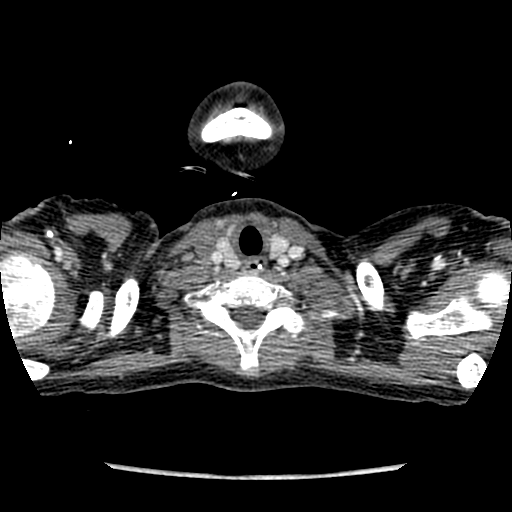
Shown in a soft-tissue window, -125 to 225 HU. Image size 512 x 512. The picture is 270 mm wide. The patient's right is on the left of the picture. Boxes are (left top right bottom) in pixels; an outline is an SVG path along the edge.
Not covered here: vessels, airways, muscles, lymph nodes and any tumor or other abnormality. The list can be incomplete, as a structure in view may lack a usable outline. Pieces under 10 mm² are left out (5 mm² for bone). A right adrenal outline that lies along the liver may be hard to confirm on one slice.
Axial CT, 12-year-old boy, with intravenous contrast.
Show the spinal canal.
Outline M243 305L255 306L260 311V318L256 322L251 324H243L239 322L235 314L236 310Z.
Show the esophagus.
At (246 256 266 272).
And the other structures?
Bones: outline M13 256L26 258L32 265L38 264L50 277L54 292L53 305L46 321L47 324L32 333L33 337L27 341H19L14 337L4 302L1 263L10 260Z; (23 360 48 379); outline M93 292L101 293L103 297V306L99 320L92 328L84 324L81 319L84 315L90 295Z; outline M130 279H132L136 283L138 288V300L135 310L125 326L119 332L112 335L110 333L112 324L111 322L116 305V294L122 285Z; outline M244 276H254L274 286H281L289 294L278 289L275 298L269 303L270 307L258 306L255 303L250 305L222 303L220 305L240 330L253 333L263 324L268 313L278 307L290 308L302 321L301 329L295 333L282 324L269 331L257 349V365L246 369L240 365L241 354L233 338L222 327L207 319L195 305L197 302L209 301L218 290L220 292L228 290L229 287H224V284Z; outline M234 108H245L258 115L270 127L271 132L269 136L266 138H256L240 134L215 141H205L202 138V130L204 127L220 114Z; outline M362 262H367L374 268L382 283L383 299L382 306L380 309L375 308L364 298L358 286L357 269Z; outline M462 297L466 299L467 303L474 310L483 312L488 317L490 320L488 328L463 331L455 334H428L417 338L412 336L407 327V321L409 316L414 312L426 315L434 314L445 309L452 300L457 302Z; outline M472 353L478 355L483 360L484 369L473 386L465 387L462 385L457 376V366L464 358Z; outline M490 273L499 274L508 283L506 298L502 300L504 302L494 307L489 306L491 303L490 302L482 301V299L478 297L479 292L477 290L479 287V282L485 277L484 275Z
Skin surface: outline M53 196L112 202L143 212L164 228L181 224L215 202L253 196L273 201L338 232L357 230L412 206L458 204L510 222V302L481 377L469 396L452 407L315 387L248 392L203 384H182L121 394L48 395L30 377L1 303L0 239L1 222Z; outline M233 82H248L263 89L275 102L284 126L283 141L274 157L245 176L230 175L201 162L194 154L187 134L190 118L201 100L213 90Z